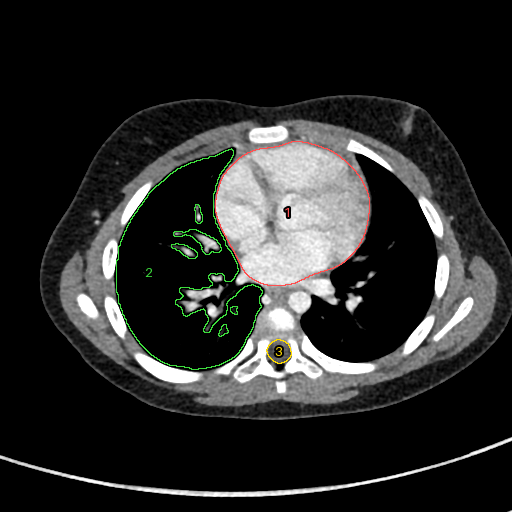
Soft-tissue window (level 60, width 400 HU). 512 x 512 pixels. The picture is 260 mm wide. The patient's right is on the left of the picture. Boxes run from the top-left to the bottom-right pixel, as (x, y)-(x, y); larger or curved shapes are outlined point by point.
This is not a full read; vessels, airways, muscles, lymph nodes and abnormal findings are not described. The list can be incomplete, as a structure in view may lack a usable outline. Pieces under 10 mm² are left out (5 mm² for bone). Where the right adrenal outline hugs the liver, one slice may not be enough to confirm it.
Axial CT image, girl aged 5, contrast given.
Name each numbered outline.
1: heart
2: right lung
3: spinal canal
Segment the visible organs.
Spinal canal at (266, 339)-(291, 363). The right lung is at outline (231, 148) (233, 155) (215, 186) (213, 215) (238, 271) (231, 281) (225, 281) (221, 273) (211, 273) (208, 277) (212, 285) (209, 287) (181, 287) (179, 291) (183, 296) (175, 303) (186, 316) (203, 308) (208, 317) (203, 329) (205, 332) (226, 313) (227, 301) (244, 286) (253, 284) (260, 287) (261, 307) (243, 346) (231, 359) (198, 369) (169, 365) (151, 355) (139, 343) (122, 314) (116, 292) (118, 246) (130, 219) (156, 185) (181, 166) with a hole (196, 204) (202, 215) (199, 223) (195, 220) with a hole (190, 229) (212, 237) (221, 249) (206, 254) (192, 236) (173, 234) with a hole (176, 243) (186, 245) (197, 255) (189, 258) (171, 246); about 47.6 cm² on this slice. The left lung is at outline (363, 158) (386, 170) (417, 203) (433, 239) (435, 274) (427, 308) (408, 335) (382, 355) (351, 361) (333, 357) (319, 349) (304, 330) (302, 317) (318, 300) (347, 313) (361, 333) (375, 335) (356, 316) (359, 309) (371, 318) (384, 321) (367, 307) (360, 291) (370, 289) (371, 280) (377, 274) (390, 270) (391, 265) (368, 267) (361, 279) (349, 285) (337, 285) (332, 279) (333, 273) (343, 267) (380, 258) (397, 242) (394, 237) (381, 253) (361, 250) (370, 239) (376, 219) (378, 191) (364, 168) with a hole (339, 329) (344, 333) (349, 347) (345, 344) (341, 346) (338, 343) (337, 331); about 32.1 cm² on this slice. Heart: outline (291, 141) (327, 148) (356, 171) (369, 197) (368, 220) (358, 247) (341, 264) (295, 283) (267, 285) (252, 279) (242, 269) (218, 222) (215, 199) (223, 174) (239, 157) (255, 149); about 44.4 cm² on this slice. Esophagus: (267, 287)-(288, 300). The nipple region of the left breast is at (401, 105)-(419, 135); about 1.1 cm² on this slice. Skeleton: (78, 295)-(96, 317); (102, 242)-(117, 276); outline (109, 298) (116, 303) (123, 319) (125, 329) (122, 334) (116, 332) (108, 318) (105, 302); (122, 186)-(147, 220); outline (141, 354) (171, 368) (192, 372) (196, 374) (197, 377) (193, 381) (185, 382) (167, 381) (161, 379) (141, 365) (137, 358); outline (263, 340) (267, 342) (265, 354) (266, 359) (271, 367) (279, 374) (278, 377) (258, 374) (248, 380) (241, 381) (235, 376) (233, 370) (226, 373) (221, 371) (221, 369) (225, 365) (235, 361) (240, 356) (248, 343) (251, 343) (255, 346); (250, 126)-(286, 142); (269, 308)-(293, 329); (277, 382)-(284, 391); outline (305, 339) (307, 339) (317, 350) (330, 358) (355, 364) (369, 364) (371, 369) (362, 373) (343, 373) (327, 370) (315, 377) (310, 377) (300, 371) (288, 371) (286, 366) (292, 354) (291, 342) (299, 344); outline (351, 142) (356, 142) (370, 150) (377, 155) (384, 162) (384, 164) (374, 160) (367, 155) (356, 151) (352, 151) (349, 148) (349, 144); outline (427, 318) (432, 319) (432, 324) (429, 331) (414, 349) (408, 352) (406, 351) (405, 345) (409, 337) (415, 329); outline (422, 200) (426, 200) (437, 213) (442, 226) (442, 231) (440, 234) (435, 233) (431, 228) (420, 204); (436, 257)-(449, 294); outline (466, 299) (469, 299) (472, 302) (467, 314) (438, 337) (437, 335) (439, 332) (450, 321) (460, 305). Outer skin contour at outline (333, 95) (368, 95) (402, 100) (424, 110) (441, 128) (457, 151) (484, 210) (510, 244) (510, 326) (482, 355) (447, 380) (403, 401) (354, 413) (277, 420) (189, 415) (149, 405) (96, 372) (48, 315) (40, 291) (40, 267) (52, 232) (105, 140) (130, 116) (166, 102) (221, 99) (255, 105) (280, 105).